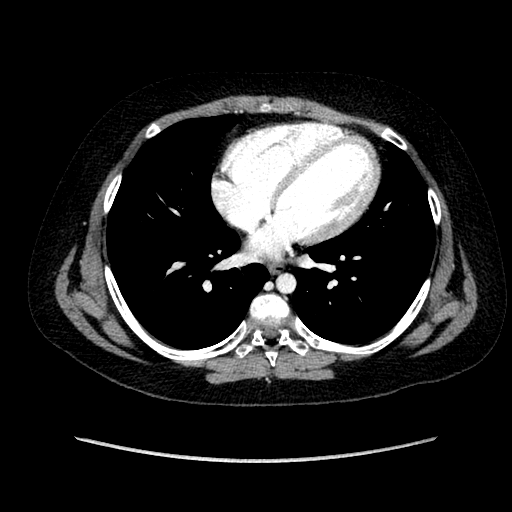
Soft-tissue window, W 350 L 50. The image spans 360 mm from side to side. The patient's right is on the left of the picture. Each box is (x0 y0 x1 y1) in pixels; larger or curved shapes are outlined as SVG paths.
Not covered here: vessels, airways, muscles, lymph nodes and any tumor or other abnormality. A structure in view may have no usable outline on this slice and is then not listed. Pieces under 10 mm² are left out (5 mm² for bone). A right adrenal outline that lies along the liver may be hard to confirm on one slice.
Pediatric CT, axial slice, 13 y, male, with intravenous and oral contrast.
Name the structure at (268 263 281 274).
Esophagus.
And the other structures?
- Spinal canal: (263 325 280 342)
- Right lung: outline M213 116L237 118L235 124L215 141L211 151L209 195L223 222L239 238V246L213 264L209 271L222 272L233 268L241 271L250 264H260L269 277L252 297L239 324L226 337L212 345L182 349L151 333L132 312L112 271L106 230L108 215L122 179L138 151L174 124Z with a hole M156 192L182 216L173 214L159 200Z with a hole M178 259L188 264L163 281L166 269Z with a hole M205 279L212 283V290L207 294L201 288Z
- Left lung: outline M389 144L409 157L425 186L435 235L433 256L413 300L386 331L358 343L333 341L315 333L296 312L292 302L298 284L294 271L297 268H316L332 274L336 270L334 263L315 261L307 250L343 234L364 217L386 174Z with a hole M387 201L392 202L390 209L383 212L381 208Z with a hole M341 253L346 257L344 262L338 260Z with a hole M333 277L338 284L328 290L325 286Z
- Heart: outline M274 122H324L359 134L374 147L381 165V177L370 204L351 226L280 259L262 261L248 255L238 232L217 209L212 199L211 184L220 156L236 137L256 126Z
- Bones: outline M118 176H120L119 185L111 205L106 211L104 209V199L107 189L113 180Z; outline M107 268L111 272L123 300L140 328L148 337L164 347L178 351H191L207 348L226 339L236 331L243 322L245 323L244 333L234 347L224 353H219L212 357L197 360H180L163 355L146 343L129 326L120 313L106 281L105 271Z; (147 124 159 136); (236 346 251 357); (251 294 288 317); (252 331 263 345); (266 352 277 365); outline M283 330H286L288 332L287 336L293 342L297 343L296 347L299 350H306L303 354L295 351L287 343H280L281 333Z; outline M427 280L429 281V287L426 296L414 318L401 333L375 351L356 355L343 351H332L316 348L313 347L298 332L296 328L295 323L297 318L307 329L317 336L344 348H363L370 346L387 337L394 331Z; outline M387 128L405 144V148H401L396 143L382 136V133Z; (428 190 440 222)
- Skin surface: outline M223 70L324 71L368 76L404 88L438 113L457 137L479 180L495 225L508 288L497 338L483 359L442 381L356 401L260 407L198 405L159 399L118 385L76 361L41 333L28 304L30 258L53 193L84 137L110 108L144 86L180 74Z